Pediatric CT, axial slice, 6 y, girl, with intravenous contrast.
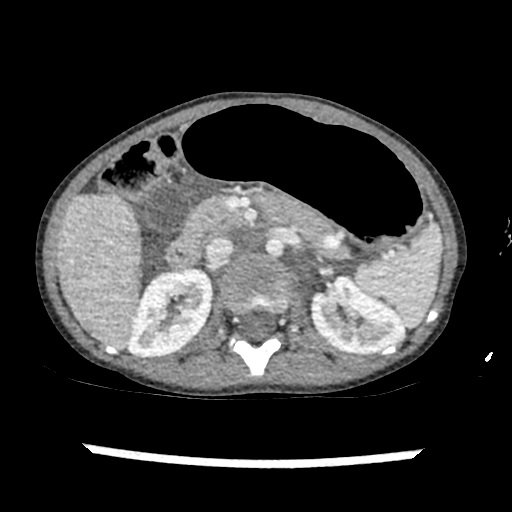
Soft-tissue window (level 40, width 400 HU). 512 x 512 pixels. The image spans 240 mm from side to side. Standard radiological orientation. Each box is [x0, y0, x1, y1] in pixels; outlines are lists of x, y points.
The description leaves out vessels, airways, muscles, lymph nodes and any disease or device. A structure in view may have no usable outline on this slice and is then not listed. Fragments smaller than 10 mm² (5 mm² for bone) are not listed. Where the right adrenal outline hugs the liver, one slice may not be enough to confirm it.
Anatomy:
Liver: outline 84,192 118,196 129,204 137,223 140,292 122,349 102,343 80,325 60,285 58,240 62,217 70,201; 23.1 cm²
Large intestine: outline 162,131 170,131 176,137 179,163 172,173 147,191 139,204 117,193 97,188 97,173 113,157 130,144 145,137 155,136; 8.2 cm²
Right kidney: outline 191,269 203,271 213,290 210,310 200,330 173,353 155,357 132,354 128,350 128,339 149,283 161,274; 12.1 cm²
Gallbladder: [144, 182, 191, 234]; 4.3 cm²
Duodenum: [165, 233, 203, 268]; 2.1 cm²
Stomach: outline 242,101 277,102 325,120 367,130 382,138 407,163 421,184 426,210 418,228 396,245 376,252 366,251 329,221 285,193 260,183 226,183 194,174 179,150 182,129 196,116; 47.1 cm²
Pancreas: [185, 193, 245, 241]; outline 261,189 274,191 289,198 330,225 335,231 323,239 323,244 328,248 345,246 351,254 350,257 344,261 329,259 316,251 293,226 273,223 264,219 258,211 254,195 257,190; 9.8 cm²
Spinal canal: [239, 307, 275, 340]
Left kidney: outline 338,276 348,278 364,294 383,302 398,314 405,328 405,337 401,342 375,353 356,354 334,347 318,332 311,315 312,299 315,293 325,292; 10.9 cm²
Spleen: outline 431,221 438,226 442,239 437,286 421,321 409,329 396,307 383,296 372,295 364,290 355,280 354,273 365,262 391,258 407,248; 10.9 cm²
Bones: outline 272,339 276,340 279,343 278,348 268,358 262,373 259,375 253,374 243,358 235,351 233,347 233,342 243,341 252,347 257,348 268,340
Skin surface: outline 220,93 282,93 333,102 402,138 420,152 441,176 463,225 465,264 442,331 417,358 379,379 333,393 315,396 258,393 196,399 152,389 103,368 77,352 59,332 43,303 36,275 38,228 44,209 58,185 95,150 144,120 180,104